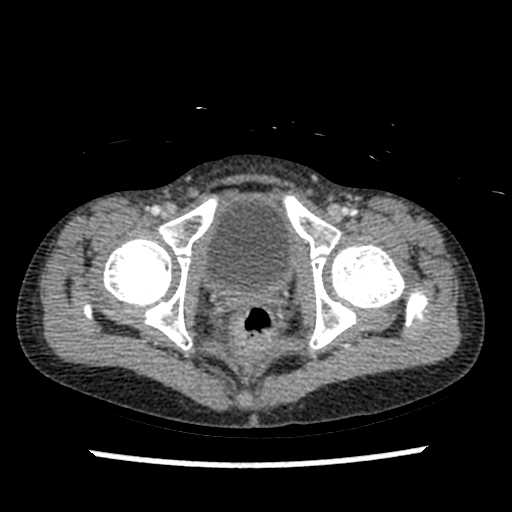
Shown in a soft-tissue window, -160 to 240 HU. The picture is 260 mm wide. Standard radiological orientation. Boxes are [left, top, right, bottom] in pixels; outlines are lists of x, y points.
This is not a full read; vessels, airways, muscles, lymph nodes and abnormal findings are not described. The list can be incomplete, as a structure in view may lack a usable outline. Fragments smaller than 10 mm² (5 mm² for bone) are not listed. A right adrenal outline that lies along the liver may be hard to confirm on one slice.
Axial CT, female aged 9, IV and oral contrast given.
On this slice:
The urinary bladder is at outline 242,195 258,195 273,200 285,215 291,232 293,273 285,286 272,293 229,296 214,293 204,286 203,253 216,214 226,200. The rectum is at outline 251,303 263,303 270,307 277,327 277,339 259,367 250,376 244,377 229,346 227,328 234,312. Right femoral head at [84, 304, 93, 319]; outline 135,239 144,239 157,244 171,259 171,272 164,293 148,303 129,303 118,299 107,289 103,279 106,263 112,253 121,245. Left proximal femur: outline 353,246 372,246 390,258 404,285 404,289 398,297 376,307 361,307 340,298 335,293 331,279 334,260 342,251; outline 412,293 422,294 426,298 427,302 423,318 421,319 416,313 411,320 410,324 408,325 407,306 409,297. Other bones: outline 209,199 216,202 211,222 206,230 192,242 190,255 184,253 179,255 190,260 187,266 184,290 183,321 191,345 189,348 183,349 161,330 145,322 145,313 149,309 172,298 181,278 178,256 163,238 159,228 185,215; outline 287,196 293,196 309,212 340,233 337,242 327,254 320,253 316,256 325,258 321,278 328,297 351,310 355,314 356,321 328,343 316,349 310,345 316,324 311,247 290,221 284,202. Skin surface: outline 248,153 297,162 347,186 384,190 403,196 427,209 446,225 471,263 485,314 481,350 461,379 434,395 385,413 320,425 235,430 175,423 123,409 63,387 30,363 22,351 16,331 18,293 36,248 58,220 79,205 104,194 156,187 204,162.